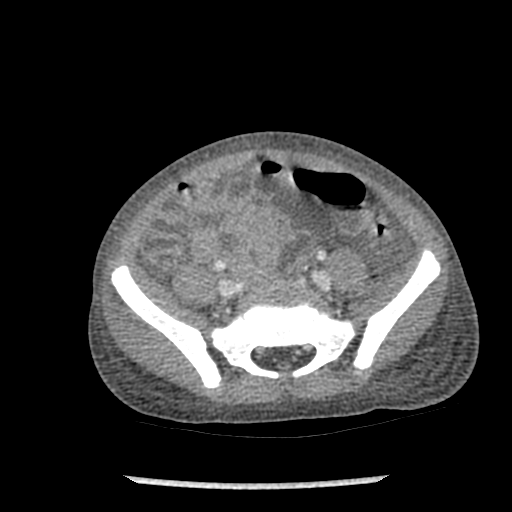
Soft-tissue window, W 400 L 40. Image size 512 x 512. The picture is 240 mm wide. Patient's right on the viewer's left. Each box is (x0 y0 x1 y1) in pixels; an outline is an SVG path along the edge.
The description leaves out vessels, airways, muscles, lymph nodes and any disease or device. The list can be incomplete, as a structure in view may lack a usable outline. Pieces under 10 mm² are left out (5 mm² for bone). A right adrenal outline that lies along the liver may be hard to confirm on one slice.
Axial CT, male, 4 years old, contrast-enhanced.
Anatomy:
| Label | Position |
|---|---|
| Large intestine | outline M258 154L347 169L372 188L376 197L375 205L371 210L362 213L336 217L317 215L276 193L258 177L254 171Z |
| Bones | outline M120 266L127 267L136 285L156 306L200 333L205 342V350L215 364L220 377L217 386H205L195 367L177 346L125 302L111 279L112 273Z; outline M304 304L330 319L349 322L354 333L335 359L309 373L293 374L316 355V348L310 343L254 347L249 353L250 359L259 368L276 372L278 376L274 378L254 375L231 364L213 343L212 333L216 328L227 327L254 306L291 308Z; outline M425 250L433 254L439 265V273L395 321L378 346L369 366L363 369L357 367L354 365V361L364 337L368 320L400 292L415 271Z |
| Skin surface | outline M262 131L310 134L356 150L405 181L437 215L463 268L479 330L473 369L451 396L418 409L377 411L350 417L245 425L192 424L144 415L123 403L106 386L90 351L88 317L94 263L112 219L135 190L178 158L223 138Z |